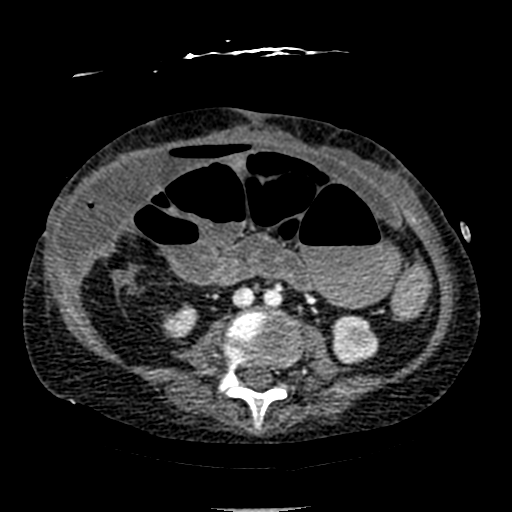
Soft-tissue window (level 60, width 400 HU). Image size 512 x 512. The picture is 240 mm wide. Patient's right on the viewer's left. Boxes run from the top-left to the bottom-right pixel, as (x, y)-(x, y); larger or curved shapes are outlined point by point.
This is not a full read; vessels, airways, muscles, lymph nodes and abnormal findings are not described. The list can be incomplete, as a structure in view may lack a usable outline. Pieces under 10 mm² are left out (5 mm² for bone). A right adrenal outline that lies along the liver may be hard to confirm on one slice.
Axial CT, male aged 4, with intravenous contrast.
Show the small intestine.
Outline (215, 160) (227, 162) (258, 178) (294, 172) (307, 176) (316, 184) (338, 182) (355, 190) (370, 205) (384, 234) (399, 250) (400, 266) (392, 288) (371, 305) (345, 308) (328, 301) (315, 290) (297, 291) (279, 280) (255, 277) (232, 285) (210, 286) (178, 277) (160, 249) (133, 226) (131, 218) (143, 202) (170, 181) (199, 164).
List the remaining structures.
Large intestine: outline (255, 150) (280, 151) (302, 157) (318, 166) (329, 178) (325, 182) (319, 182) (314, 180) (305, 172) (292, 169) (270, 175) (259, 176) (237, 166) (234, 163) (234, 158) (246, 152); (389, 261)-(431, 321)
Right kidney: (163, 305)-(197, 338)
Left kidney: (333, 315)-(378, 364)
Skeleton: outline (228, 348) (236, 350) (242, 358) (242, 360) (232, 370) (238, 384) (241, 387) (259, 393) (266, 392) (273, 388) (281, 388) (286, 393) (284, 398) (275, 399) (268, 404) (263, 414) (261, 423) (258, 426) (253, 422) (250, 405) (244, 399) (240, 397) (232, 397) (228, 395) (224, 389) (223, 390) (220, 388) (223, 379) (230, 370) (229, 365) (231, 359) (227, 352); (229, 312)-(263, 339)
Outer skin contour: outline (210, 107) (306, 117) (365, 136) (392, 153) (448, 216) (471, 261) (479, 293) (480, 321) (468, 359) (449, 388) (435, 402) (407, 419) (366, 431) (293, 443) (204, 443) (151, 435) (62, 399) (40, 381) (26, 349) (22, 306) (32, 254) (56, 197) (91, 156) (128, 130) (168, 114)